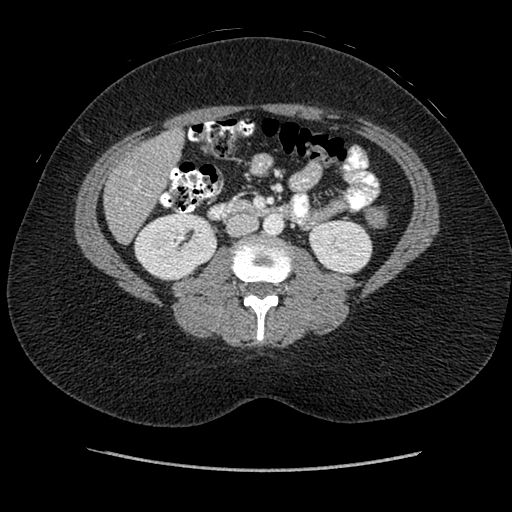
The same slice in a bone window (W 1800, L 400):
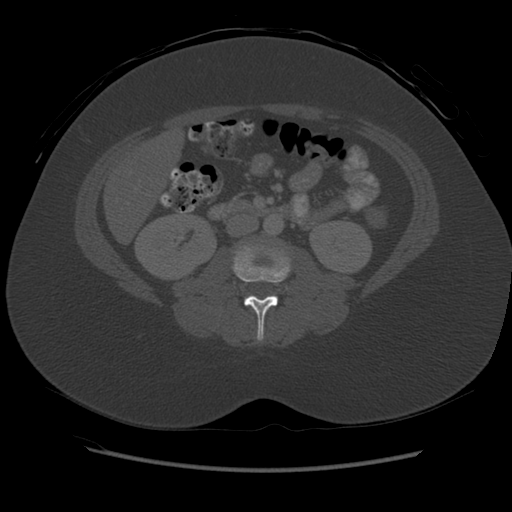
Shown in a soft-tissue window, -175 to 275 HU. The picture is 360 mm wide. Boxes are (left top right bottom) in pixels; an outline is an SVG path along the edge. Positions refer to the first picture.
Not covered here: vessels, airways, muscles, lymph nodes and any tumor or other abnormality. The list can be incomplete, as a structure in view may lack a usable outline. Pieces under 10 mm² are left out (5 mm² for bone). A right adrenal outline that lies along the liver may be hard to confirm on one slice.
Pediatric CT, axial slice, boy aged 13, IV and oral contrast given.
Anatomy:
Liver: outline M176 127L184 132L179 158L132 239L122 244L115 238L106 220L103 203L106 181L114 167L132 150Z. Right kidney: outline M182 213L199 216L209 223L216 240L215 249L207 260L183 277L176 279L157 277L138 260L134 251L136 237L153 220Z. Large intestine: outline M182 160H191L196 166L204 162H210L223 175L222 189L219 194L203 199L190 212H177L171 208L164 207L159 201L161 194L168 189L172 169Z; outline M228 117L251 118L255 123V127L250 136L246 138L238 137L235 140L234 149L227 157L220 158L203 153L200 149V146L204 143L202 140L196 142L188 139L187 130L191 125Z; outline M263 116H273L280 120H293L307 126L314 132L342 136L348 148L347 158L341 163L324 167L321 162L312 161L307 157H300L295 152L287 155L282 151L276 136L267 139L260 131L259 121Z; outline M382 204H385L389 207V214L386 227L384 229H373L367 223L363 214V209Z. Duodenum: outline M238 200H246L258 208H277V211L270 212L262 217L246 212H234L219 220H213L207 217L206 212L216 204Z. Small intestine: outline M260 152H265L273 158V164L269 172L265 176H256L249 171V165L252 156Z; outline M353 144H357L366 151L367 169L377 178L379 184V192L372 202L356 212L338 213L307 231L302 230L279 212V207L288 202L294 193L287 184L288 178L310 162L319 163L322 167L319 179L306 191L309 204L313 208L324 206L340 191L347 188L349 185L340 171L350 156V148Z. The spinal canal is at outline M256 281L269 282L272 287L270 294L264 297H258L254 295L250 288L251 285Z. Left kidney: outline M330 221L352 222L360 226L367 234L371 243V253L366 263L360 269L348 273L334 271L324 266L316 257L310 244L309 234L314 227Z. Bones: outline M245 245H250V247L257 245L258 248L263 246L266 251L268 248H273L278 251L282 250L284 252L283 255L289 259L290 267L286 276L281 281L277 282L265 280L246 282L237 276L232 267L234 264V257L236 255L235 252L241 248L240 246Z with a hole M260 249H263L264 252L274 260V263L270 267L255 266L251 261Z; outline M249 295H254L260 299H263L268 295H275L278 300L277 304L271 306L265 313L263 324V337L260 340L256 337L258 317L251 306H246L244 304V299Z. Skin surface at outline M246 35L317 42L347 52L389 74L438 117L497 211L510 235L509 298L486 363L469 382L444 400L394 419L338 423L309 415L273 399L260 398L193 427H141L98 413L69 398L34 366L20 345L7 303L10 257L44 166L66 131L104 89L133 68L185 46Z.